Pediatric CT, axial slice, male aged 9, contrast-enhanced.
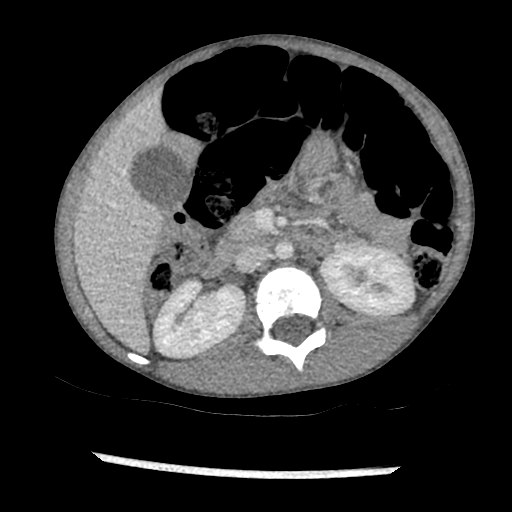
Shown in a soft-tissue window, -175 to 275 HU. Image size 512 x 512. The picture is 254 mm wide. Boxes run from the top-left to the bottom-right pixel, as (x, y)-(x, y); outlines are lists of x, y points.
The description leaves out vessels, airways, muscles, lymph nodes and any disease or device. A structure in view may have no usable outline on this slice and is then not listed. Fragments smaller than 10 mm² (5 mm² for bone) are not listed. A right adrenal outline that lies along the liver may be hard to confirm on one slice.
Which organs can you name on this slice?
Liver, gallbladder, large intestine, right kidney, small intestine, duodenum, pancreas, spinal canal, left kidney and stomach.
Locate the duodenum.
Outline (294, 227) (327, 232) (333, 238) (333, 245) (325, 254) (319, 256) (311, 249) (296, 248) (289, 240) (280, 240) (272, 248) (261, 243) (253, 243) (243, 247) (235, 254) (231, 266) (226, 272) (211, 278) (205, 278) (202, 275) (208, 258) (223, 240) (229, 238) (236, 242) (249, 241) (266, 234) (277, 235).
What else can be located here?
- Liver: outline (160, 85) (158, 105) (165, 131) (157, 144) (140, 147) (126, 169) (127, 183) (135, 196) (165, 214) (163, 229) (143, 277) (141, 307) (150, 348) (147, 354) (141, 354) (114, 338) (96, 317) (76, 275) (74, 223) (82, 189) (102, 144) (118, 122)
- Gallbladder: outline (152, 146) (171, 150) (186, 163) (189, 170) (191, 178) (189, 189) (183, 200) (175, 207) (167, 209) (154, 207) (137, 195) (131, 186) (129, 167) (133, 158) (143, 148)
- Large intestine: outline (175, 241) (189, 244) (197, 253) (201, 266) (197, 272) (186, 276) (172, 288) (157, 308) (152, 321) (148, 322) (142, 297) (146, 272) (151, 260); outline (245, 43) (285, 46) (359, 66) (382, 77) (412, 104) (449, 165) (454, 183) (454, 245) (447, 269) (434, 290) (428, 293) (419, 290) (406, 260) (410, 250) (407, 236) (410, 223) (377, 209) (358, 167) (333, 136) (318, 129) (309, 134) (288, 175) (279, 181) (270, 181) (228, 225) (212, 231) (202, 229) (182, 210) (181, 205) (190, 191) (194, 166) (204, 144) (166, 125) (161, 112) (164, 82) (187, 64)
- Right kidney: outline (191, 278) (199, 278) (205, 292) (226, 283) (237, 285) (245, 296) (246, 309) (238, 328) (217, 345) (192, 357) (171, 358) (161, 354) (154, 346) (154, 320) (172, 292)
- Small intestine: outline (177, 207) (179, 207) (187, 218) (200, 230) (213, 232) (208, 236) (210, 251) (204, 262) (202, 262) (202, 259) (197, 250) (189, 242) (182, 239) (173, 240) (159, 253) (154, 254) (166, 224) (167, 211); outline (167, 130) (181, 134) (203, 144) (195, 159) (192, 169) (190, 169) (187, 162) (178, 153) (161, 144) (162, 136); outline (315, 131) (332, 138) (343, 169) (324, 186) (324, 199) (330, 204) (343, 205) (362, 191) (367, 192) (381, 215) (408, 223) (405, 232) (408, 248) (401, 255) (371, 243) (341, 245) (326, 218) (289, 217) (276, 201) (252, 209) (253, 202) (270, 183) (279, 183) (289, 177)
- Pancreas: (232, 213)-(264, 240)
- Spinal canal: (275, 313)-(310, 343)
- Left kidney: outline (346, 245) (378, 246) (398, 256) (408, 267) (413, 279) (413, 304) (396, 315) (368, 315) (358, 313) (341, 303) (326, 285) (320, 265) (328, 254)
- Stomach: (325, 173)-(358, 203)
- Bones: (128, 353)-(147, 364); outline (286, 267) (301, 270) (308, 275) (321, 299) (315, 317) (297, 312) (287, 313) (279, 316) (267, 330) (272, 339) (294, 347) (314, 332) (322, 328) (325, 330) (325, 341) (306, 354) (301, 369) (297, 368) (287, 356) (266, 354) (257, 345) (264, 336) (264, 326) (256, 310) (258, 304) (256, 294) (260, 282) (273, 270)
- Skin surface: outline (282, 36) (308, 38) (354, 52) (408, 82) (438, 108) (459, 142) (471, 180) (473, 232) (469, 254) (458, 282) (430, 322) (403, 350) (370, 373) (338, 385) (264, 397) (217, 398) (184, 393) (153, 381) (111, 357) (77, 320) (64, 293) (55, 255) (54, 227) (59, 197) (70, 169) (88, 140) (108, 115) (144, 81) (208, 48)